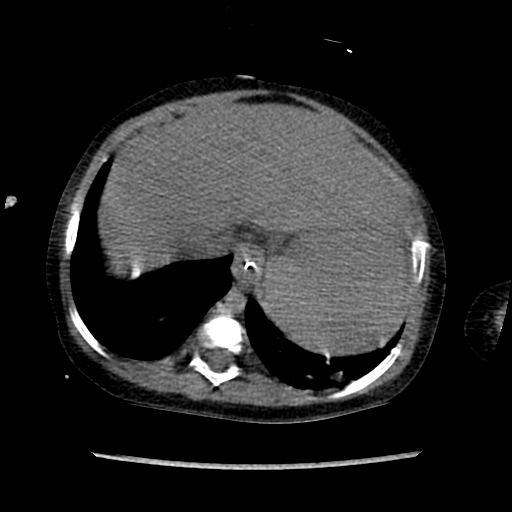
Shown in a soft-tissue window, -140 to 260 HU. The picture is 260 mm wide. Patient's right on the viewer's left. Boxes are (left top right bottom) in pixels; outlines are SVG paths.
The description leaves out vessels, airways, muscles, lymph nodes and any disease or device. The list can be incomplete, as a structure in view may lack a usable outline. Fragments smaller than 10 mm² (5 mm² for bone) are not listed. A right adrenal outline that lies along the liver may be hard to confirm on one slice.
Axial CT, female aged 2.
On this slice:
- Spinal canal: (206 348 229 371)
- Right lung: outline M105 168L107 172L95 206L93 263L107 278L133 282L177 262L214 260L226 256L231 259L229 288L207 309L177 347L154 359L128 357L107 347L88 328L74 300L70 267L80 218L86 197L99 172Z; 31.7 cm²
- Left lung: outline M252 299L289 340L327 359L370 352L383 348L395 336L397 338L384 358L360 377L341 386L323 389L297 388L273 376L255 353L244 321L246 304Z; 13.4 cm²
- Esophagus: (232 242 265 283); 3.1 cm²
- Liver: outline M221 102L284 104L313 110L331 117L351 132L377 158L403 202L411 229L412 254L398 237L380 229L321 227L294 232L286 243L270 254L261 243L244 239L235 241L217 258L174 260L133 276L110 273L104 263L98 209L121 153L138 133L156 122L196 103Z; 97.0 cm²
- Spleen: outline M346 228L379 232L395 238L404 246L409 261V299L402 323L382 346L362 353L325 355L306 349L286 336L266 313L253 290L265 277L269 259L297 233Z; 40.5 cm²
- Bones: (66 210 78 252); outline M74 312H76L89 333L96 341L97 346L102 353L94 348L84 338L76 327L72 319V315Z; outline M196 357L199 358L214 373H225L231 367L234 366L237 368V374L215 385L204 374L196 369L195 365L191 364V362Z; (205 316 241 351); outline M394 348H398L399 353L388 368L373 381L361 389L351 393L336 397L334 396L335 394L344 391L353 382L372 371L391 354Z; (412 240 427 279)
- Skin surface: outline M230 75H247L312 88L359 106L394 134L427 193L444 247V300L433 341L421 367L407 386L386 403L345 415L297 423H253L143 407L122 401L93 383L75 367L62 346L46 283L47 248L60 197L88 145L114 116L159 90L188 80Z; (464 286 510 354)